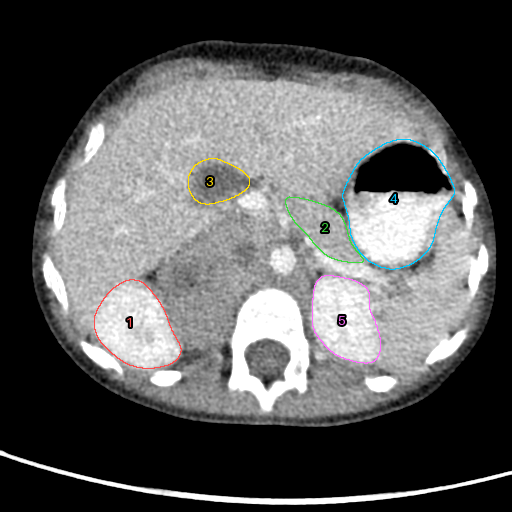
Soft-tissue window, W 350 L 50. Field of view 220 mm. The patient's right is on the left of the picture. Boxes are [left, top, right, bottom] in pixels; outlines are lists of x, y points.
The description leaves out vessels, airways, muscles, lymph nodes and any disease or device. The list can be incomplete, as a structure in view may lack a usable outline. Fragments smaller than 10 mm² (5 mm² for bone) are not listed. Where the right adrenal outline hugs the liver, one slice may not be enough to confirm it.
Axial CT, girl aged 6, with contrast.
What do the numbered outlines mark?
1: right kidney
2: pancreas
3: gallbladder
4: stomach
5: left kidney
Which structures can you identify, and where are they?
Liver: outline 227,79 294,83 355,96 395,114 415,128 423,141 396,136 370,148 354,163 337,192 328,199 296,195 218,156 198,159 186,175 190,198 200,206 221,205 226,213 216,224 147,272 116,281 96,303 90,329 84,330 72,311 62,264 64,224 78,181 110,134 141,105 180,86. Right kidney at outline 129,279 143,282 165,311 181,348 178,358 168,365 154,368 129,365 112,354 96,335 94,315 98,306 113,287. Gallbladder at [188, 158, 249, 204]. Vertebral canal: [247, 340, 287, 374]. The pancreas is at outline 289,196 312,200 329,206 338,212 345,223 351,243 363,258 363,261 341,261 324,254 290,216 285,204 285,199. The left adrenal is at [304, 256, 330, 278]. Left kidney: outline 324,275 349,278 367,288 369,308 380,337 380,351 374,361 364,363 340,357 330,351 314,332 313,290 316,281. Stomach at outline 396,139 410,139 430,149 447,171 454,194 439,217 428,250 409,265 389,269 368,261 355,246 342,193 359,160 382,144. Spleen at outline 448,206 455,210 467,239 469,265 463,280 468,298 465,315 457,326 441,337 418,366 407,371 389,371 378,363 382,352 379,318 389,301 404,295 412,279 434,262 438,226. Bone: outline 47,258 51,261 63,282 67,298 66,309 58,299 52,288 46,282 43,267; [52, 181, 65, 230]; [81, 342, 121, 373]; [85, 124, 103, 161]; [151, 370, 180, 386]; outline 267,289 279,290 296,303 303,336 308,345 305,389 302,392 296,387 286,389 274,399 269,410 262,408 251,391 232,389 229,386 233,368 232,338 238,314 251,296 with a hole 263,337 281,341 289,348 291,356 284,371 285,380 274,383 268,391 257,378 248,373 243,356 244,349 250,342; [366, 376, 395, 391]; outline 463,330 463,339 449,355 437,359 431,363 426,362 427,357 440,342 440,340 444,338 449,340 458,332; [463, 182, 476, 208]; [478, 246, 487, 274]. Body surface (skin): outline 205,39 305,44 373,60 418,87 459,137 482,180 493,213 497,242 496,294 488,325 477,348 460,371 428,397 387,415 333,427 283,428 197,422 148,409 105,389 69,358 52,335 33,288 31,241 40,193 58,151 91,101 124,68 155,50.